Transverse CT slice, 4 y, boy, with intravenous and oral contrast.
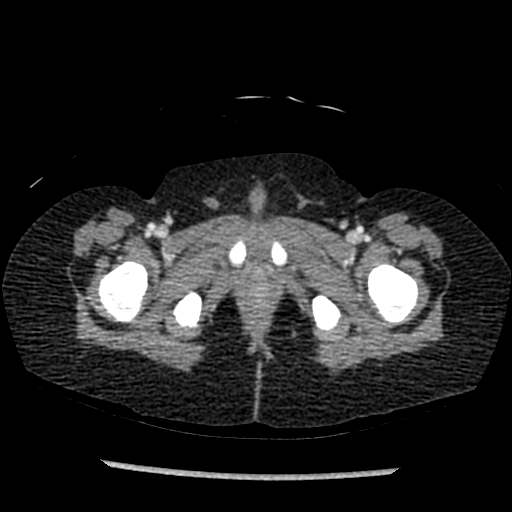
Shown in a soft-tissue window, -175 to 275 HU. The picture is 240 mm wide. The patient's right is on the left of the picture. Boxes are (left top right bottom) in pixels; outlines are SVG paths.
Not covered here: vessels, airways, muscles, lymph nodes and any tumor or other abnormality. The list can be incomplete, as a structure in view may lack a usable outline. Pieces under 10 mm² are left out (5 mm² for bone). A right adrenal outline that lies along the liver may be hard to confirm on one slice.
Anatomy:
Right proximal femur: outline M128 260L137 262L146 270L148 282L136 314L131 320L123 322L114 319L105 310L98 297V286L101 279L111 269Z
Prostate: outline M251 261H264L268 263L272 267L271 275L260 281H254L250 279L245 273L244 265Z
Left proximal femur: outline M381 264L390 265L405 272L412 277L417 284L415 306L400 322L386 320L368 292L370 273L376 266Z
Other bones: outline M190 292H193L198 295L201 300L199 318L196 322V325L191 327L187 325H180L173 313L178 303Z; (229 241 245 264); (271 242 286 264); outline M321 295L329 300L337 308L340 314L336 324L328 330L321 329L318 327L313 314L312 302L314 298Z
Outer skin contour: outline M265 153L312 156L367 192L407 188L432 194L461 211L493 242L510 262V301L485 367L469 389L446 399L324 428L205 427L148 417L74 393L45 381L27 366L1 301V267L25 231L41 214L66 196L87 188L120 186L146 192L171 171L186 164Z